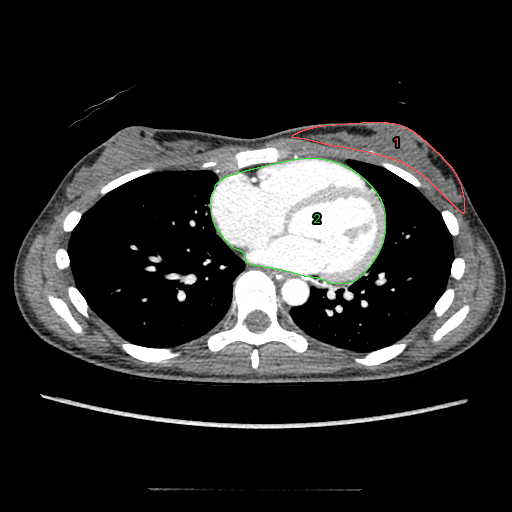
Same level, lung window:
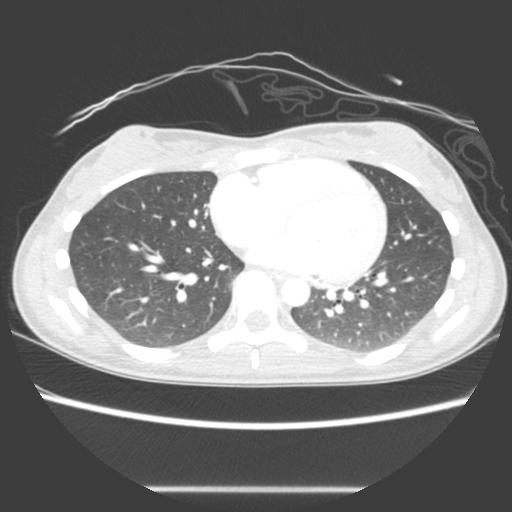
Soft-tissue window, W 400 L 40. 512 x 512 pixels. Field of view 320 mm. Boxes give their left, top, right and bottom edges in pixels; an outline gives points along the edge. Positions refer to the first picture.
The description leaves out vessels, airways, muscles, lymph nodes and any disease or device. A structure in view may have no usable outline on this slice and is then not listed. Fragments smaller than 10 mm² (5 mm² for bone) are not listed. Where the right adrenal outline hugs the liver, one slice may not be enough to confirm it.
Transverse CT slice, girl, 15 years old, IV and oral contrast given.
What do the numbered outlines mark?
1: left breast
2: heart
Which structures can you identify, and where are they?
[{"structure": "spinal canal", "location": ["outline (253, 310) (260, 310) (266, 313) (270, 320) (270, 323) (267, 328) (260, 333) (254, 333) (250, 331) (244, 323) (246, 315)"]},
{"structure": "right lung", "location": ["outline (169, 168) (210, 169) (217, 174) (218, 182) (210, 201) (211, 216) (221, 237) (239, 254) (245, 267) (234, 282) (229, 311) (213, 330) (180, 346) (146, 347) (120, 338) (92, 314) (70, 277) (66, 241) (84, 211) (99, 197) (130, 180)"]},
{"structure": "left lung", "location": ["outline (352, 161) (383, 168) (410, 184) (441, 216) (453, 250) (445, 287) (433, 306) (399, 337) (377, 346) (366, 341) (364, 345) (353, 343) (349, 338) (344, 342) (321, 339) (305, 331) (290, 312) (303, 306) (312, 290) (316, 289) (324, 291) (322, 297) (335, 303) (323, 309) (325, 314) (329, 318) (341, 314) (344, 307) (338, 300) (350, 302) (354, 299) (352, 286) (361, 278) (369, 278) (384, 246) (386, 205) (376, 188) (351, 165) with a hole (380, 271) (386, 272) (388, 281) (382, 286) (375, 286) (373, 281) with a hole (362, 298) (368, 301) (367, 308) (359, 305)"]},
{"structure": "heart", "location": ["outline (299, 158) (341, 163) (364, 178) (381, 199) (385, 214) (383, 242) (370, 266) (354, 281) (331, 283) (250, 264) (214, 225) (210, 197) (220, 179)"]},
{"structure": "esophagus", "location": ["left=270, top=271, right=287, bottom=285"]},
{"structure": "right breast", "location": ["outline (131, 126) (197, 132) (212, 136) (222, 144) (196, 153) (153, 157) (127, 163) (92, 182) (63, 207) (66, 185) (74, 166) (112, 135)"]},
{"structure": "left breast", "location": ["outline (362, 122) (399, 124) (425, 140) (456, 173) (463, 192) (464, 212) (460, 212) (425, 177) (400, 161) (366, 151) (292, 137) (299, 131) (316, 126)"]},
{"structure": "bones", "location": ["outline (51, 297) (58, 298) (65, 303) (71, 316) (79, 325) (79, 331) (75, 331) (54, 309) (50, 303)", "left=56, top=250, right=69, bottom=268", "left=64, top=212, right=80, bottom=230", "outline (70, 288) (74, 288) (77, 290) (85, 300) (85, 314) (81, 313) (71, 301) (68, 292)", "outline (138, 170) (146, 171) (143, 174) (130, 179) (108, 191) (102, 191) (102, 189) (107, 184) (116, 178)", "outline (126, 344) (132, 344) (145, 348) (163, 349) (167, 350) (172, 355) (171, 357) (160, 361) (143, 361) (128, 353) (124, 348)", "outline (251, 270) (258, 270) (271, 282) (277, 322) (284, 330) (294, 332) (306, 341) (307, 346) (303, 351) (296, 351) (280, 341) (268, 341) (260, 344) (233, 341) (215, 351) (209, 347) (208, 341) (212, 336) (231, 329) (237, 323) (236, 283) (242, 275) with a hole (254, 309) (264, 311) (271, 320) (269, 327) (257, 334) (251, 332) (242, 323) (246, 315)", "outline (265, 148) (274, 148) (277, 151) (277, 158) (274, 161) (253, 163) (242, 167) (238, 165) (236, 156) (240, 152) (260, 150)", "left=252, top=351, right=258, bottom=367", "outline (397, 344) (402, 344) (403, 348) (398, 354) (390, 359) (375, 365) (366, 365) (359, 361) (372, 352)", "outline (387, 164) (391, 164) (408, 172) (417, 180) (418, 184) (415, 185) (391, 171) (386, 166)", "outline (464, 307) (467, 308) (467, 312) (464, 318) (455, 327) (445, 333) (440, 338) (435, 339) (434, 335) (436, 332) (454, 314)", "outline (448, 290) (451, 290) (453, 292) (453, 299) (447, 309) (439, 315) (435, 310) (436, 303)", "left=442, top=212, right=457, bottom=234", "left=452, top=258, right=464, bottom=278"]},
{"structure": "skin surface", "location": ["outline (335, 122) (390, 122) (413, 131) (455, 172) (491, 236) (505, 275) (501, 311) (485, 335) (454, 360) (418, 375) (372, 383) (172, 383) (127, 377) (88, 365) (44, 341) (23, 317) (14, 291) (14, 267) (26, 234) (72, 168) (119, 131) (143, 126) (256, 138) (300, 126)"]}]